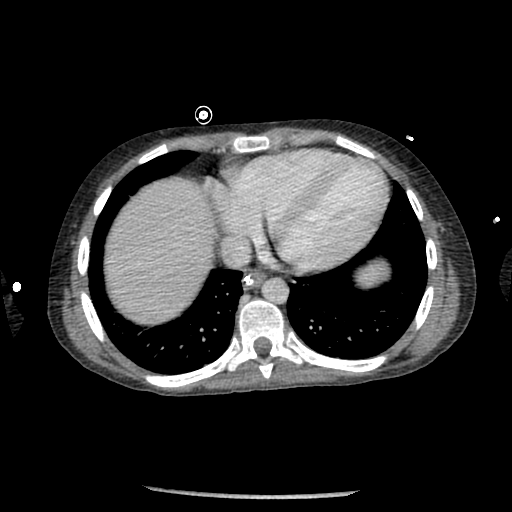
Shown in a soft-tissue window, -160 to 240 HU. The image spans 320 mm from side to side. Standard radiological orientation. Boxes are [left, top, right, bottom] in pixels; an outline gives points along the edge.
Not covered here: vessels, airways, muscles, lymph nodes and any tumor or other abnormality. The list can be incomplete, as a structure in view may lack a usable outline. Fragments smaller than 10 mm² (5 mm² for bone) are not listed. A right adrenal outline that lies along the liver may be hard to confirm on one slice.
Axial CT, 12 y, boy, IV and oral contrast given.
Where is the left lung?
Outline 395,184 405,193 425,242 427,277 415,313 405,330 388,347 374,355 341,357 321,353 296,332 288,318 290,286 299,278 323,274 349,264 364,251 380,229 with a hole 378,251 392,261 393,279 372,292 359,292 349,280 349,268 352,263 358,263.
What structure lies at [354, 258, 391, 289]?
Spleen.
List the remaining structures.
Right lung: outline 178,151 189,151 195,155 168,175 141,185 127,197 111,221 101,257 103,292 112,310 141,331 165,325 184,314 213,270 239,272 241,294 233,315 229,343 217,358 189,371 161,373 139,365 112,341 92,299 88,269 96,222 116,186 138,166
Liver: outline 172,176 196,183 206,194 217,229 213,258 197,290 180,312 159,323 140,323 122,313 110,297 104,275 106,242 125,204 147,185
Heart: outline 303,147 339,150 374,163 386,174 391,194 377,230 360,250 327,271 292,276 260,262 244,237 218,228 218,215 205,181 234,160 280,154
Esophagus: [243, 270, 267, 289]
Spinal canal: [254, 337, 272, 354]
Bones: [77, 237, 88, 273]; outline 83,293 90,300 100,323 102,330 102,339 100,339 93,332 85,316 81,299 81,295; [94, 188, 110, 214]; [139, 145, 167, 162]; outline 256,300 267,302 279,311 283,325 281,344 293,356 297,357 299,354 286,342 290,332 305,347 328,358 355,361 382,356 384,359 373,369 361,372 317,365 303,358 297,363 280,355 272,356 271,340 260,335 253,341 256,356 238,363 233,369 229,369 228,361 219,371 208,377 174,387 159,386 147,379 148,376 175,376 199,370 216,361 229,348 234,338 241,351 240,315 247,304; [234, 136, 268, 151]; [260, 364, 272, 377]; outline 338,136 366,149 373,155 373,157 363,155 339,144 336,141; [408, 190, 422, 219]; outline 429,287 433,289 432,302 423,323 419,327 417,327 416,314 422,301 422,298; [426, 240, 437, 268]
Skin surface: [9, 300, 18, 321]; outline 309,118 361,124 400,141 443,190 467,237 476,281 473,311 453,343 428,364 397,377 351,385 189,396 161,395 120,385 82,365 61,345 47,312 52,255 74,195 103,157 136,136 164,128 187,125 201,129 215,123; [502, 252, 510, 285]